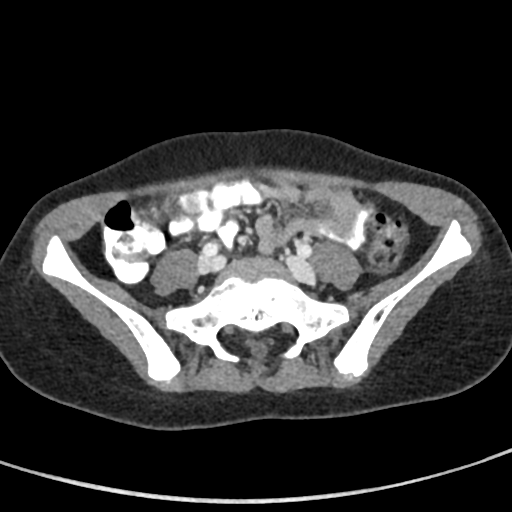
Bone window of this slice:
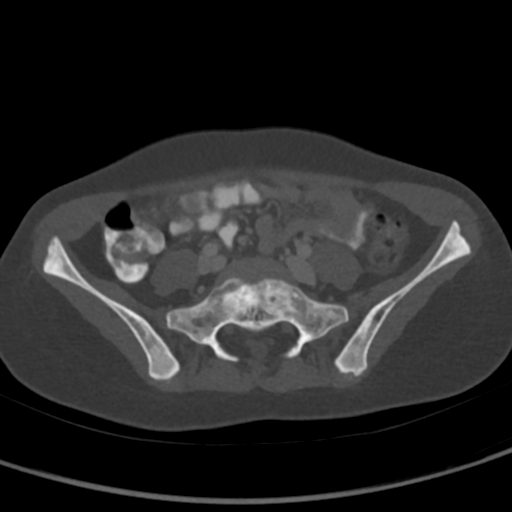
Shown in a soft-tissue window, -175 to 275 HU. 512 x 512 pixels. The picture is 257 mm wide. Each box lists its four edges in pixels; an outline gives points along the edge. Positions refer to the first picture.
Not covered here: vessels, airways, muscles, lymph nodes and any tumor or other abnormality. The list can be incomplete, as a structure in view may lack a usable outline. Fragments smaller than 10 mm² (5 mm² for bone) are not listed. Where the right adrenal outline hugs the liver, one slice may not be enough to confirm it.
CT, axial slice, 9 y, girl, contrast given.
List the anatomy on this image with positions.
Large intestine: outline (154, 195) (177, 196) (177, 203) (182, 209) (159, 225) (165, 247) (149, 261) (149, 268) (142, 280) (133, 284) (124, 283) (116, 277) (105, 259) (100, 219) (103, 213) (119, 200) (140, 200); left=360, top=209, right=410, bottom=275; 18.2 cm². The small intestine is at outline (244, 178) (359, 191) (375, 206) (364, 221) (366, 242) (359, 249) (352, 250) (327, 237) (300, 230) (272, 253) (261, 253) (255, 226) (257, 218) (266, 212) (279, 219) (286, 210) (283, 202) (271, 198) (257, 205) (233, 205) (228, 209) (227, 212) (240, 226) (231, 252) (213, 232) (170, 233) (170, 221) (183, 210) (178, 201) (182, 192) (214, 182); 24.6 cm². Bones: outline (54, 236) (59, 238) (76, 269) (92, 286) (140, 315) (164, 341) (180, 368) (168, 382) (164, 379) (155, 380) (149, 376) (146, 355) (139, 342) (127, 324) (109, 306) (81, 287) (43, 271) (42, 266) (47, 247); outline (232, 276) (250, 283) (265, 277) (282, 279) (313, 300) (344, 306) (348, 320) (321, 337) (306, 342) (292, 358) (285, 354) (296, 343) (299, 332) (289, 322) (279, 321) (256, 331) (226, 324) (215, 337) (237, 361) (223, 360) (209, 345) (199, 344) (183, 332) (167, 327) (165, 316) (169, 311) (199, 303); outline (453, 220) (459, 224) (460, 233) (470, 245) (471, 252) (426, 276) (395, 303) (370, 344) (367, 367) (360, 375) (340, 373) (334, 360) (366, 314) (381, 300) (413, 279) (425, 267) (439, 247). Skin surface: outline (272, 127) (303, 129) (333, 136) (371, 152) (447, 176) (474, 193) (510, 239) (510, 356) (475, 385) (433, 401) (347, 417) (264, 419) (178, 431) (132, 427) (67, 407) (33, 391) (1, 364) (1, 249) (38, 200) (60, 186) (166, 138) (199, 131).